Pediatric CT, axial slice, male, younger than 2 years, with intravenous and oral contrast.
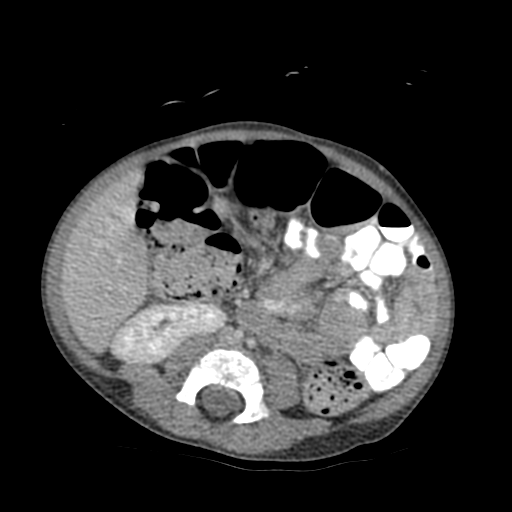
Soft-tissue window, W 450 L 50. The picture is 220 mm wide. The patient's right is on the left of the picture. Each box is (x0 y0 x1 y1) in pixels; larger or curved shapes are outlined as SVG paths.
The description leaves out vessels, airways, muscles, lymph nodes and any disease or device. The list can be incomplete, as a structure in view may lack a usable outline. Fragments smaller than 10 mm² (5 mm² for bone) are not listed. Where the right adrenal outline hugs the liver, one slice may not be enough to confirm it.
Anatomy:
[{"structure": "liver", "location": ["outline M133 169L142 172L135 190L132 227L142 239L145 249V298L114 329L107 347L98 354L77 338L68 321L60 291L63 257L68 238L83 214L106 188Z"]},
{"structure": "right kidney", "location": ["outline M184 303L212 304L223 310L227 319L213 334H190L158 362L129 363L111 353L113 336L138 311L155 304Z"]},
{"structure": "large bowel", "location": ["outline M220 139H240L246 143L256 139L309 142L332 165L372 186L382 195L383 201L373 216L357 223L322 227L304 206L297 215L277 214L275 228L268 230L264 226H250L241 206L220 190H215L210 195L209 205L222 221V229L237 238L241 245L245 269L243 286L219 305L206 301H159L147 292L146 243L133 224L144 166L149 160L174 148Z", "outline M325 359L352 365L363 375L371 389V394L365 401L344 415L336 417L317 415L308 411L302 403L301 385L306 374L314 364Z"]},
{"structure": "small bowel", "location": ["(211 192 241 220)", "outline M387 200L400 206L411 217L433 263L438 297L428 354L407 377L377 395L363 372L342 359L324 357L303 372L289 354L269 348L241 328L236 322V311L253 297L258 286L281 270L286 226L289 219L299 215L304 207L315 224L330 229L371 219Z"]},
{"structure": "bone", "location": ["outline M218 349L235 350L253 362L258 372V382L263 391L260 402L267 415L250 422H235L234 419L245 409L246 400L237 389L220 383H209L201 387L196 392L192 405L177 399L176 396L181 391L192 369L200 364V360L205 355Z"]},
{"structure": "body surface (skin)", "location": ["outline M238 122L280 126L350 148L375 161L401 187L441 249L453 295V319L447 350L437 374L416 405L391 432L379 439L318 459L289 461L243 459L177 441L142 425L102 396L69 363L50 332L43 303L46 255L62 216L77 195L101 172L133 152L211 126Z"]}]